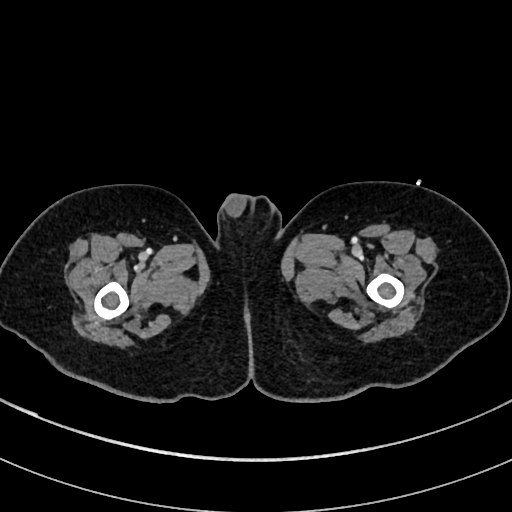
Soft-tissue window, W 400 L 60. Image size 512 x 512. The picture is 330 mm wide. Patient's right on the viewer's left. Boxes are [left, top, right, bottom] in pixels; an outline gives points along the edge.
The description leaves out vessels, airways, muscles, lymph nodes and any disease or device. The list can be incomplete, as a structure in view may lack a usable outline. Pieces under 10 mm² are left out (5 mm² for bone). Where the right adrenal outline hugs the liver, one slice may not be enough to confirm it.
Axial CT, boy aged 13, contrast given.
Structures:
Gonad (testis) at [224, 194, 246, 216]. Bones at [94, 282, 128, 319]; [366, 273, 404, 307]. Skin surface at outline 371,180 420,184 449,198 488,234 510,271 510,307 497,325 438,371 417,383 368,389 347,399 324,403 281,401 253,387 220,399 191,397 172,403 148,403 115,395 61,373 24,340 0,325 1,259 42,212 78,190 109,184 156,186 176,196 209,228 215,223 226,195 232,191 266,198 289,217 325,190.